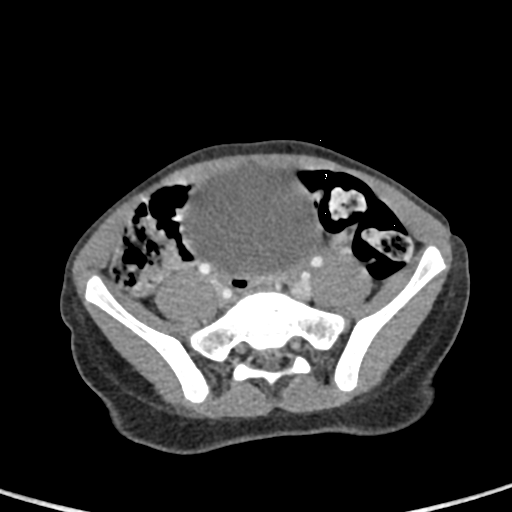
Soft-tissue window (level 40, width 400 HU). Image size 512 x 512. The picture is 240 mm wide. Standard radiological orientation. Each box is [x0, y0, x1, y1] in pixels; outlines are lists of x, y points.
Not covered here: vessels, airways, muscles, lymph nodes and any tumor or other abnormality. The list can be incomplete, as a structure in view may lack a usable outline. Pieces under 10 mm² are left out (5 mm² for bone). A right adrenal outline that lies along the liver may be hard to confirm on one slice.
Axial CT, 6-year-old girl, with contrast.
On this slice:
[{"structure": "large intestine", "location": ["outline 141,200 146,201 151,226 168,246 174,266 146,298 136,299 114,284 109,276 109,263 130,212", "outline 228,275 257,279 272,279 283,277 283,279 278,283 257,286 247,292 238,292 231,289 227,284 225,279", "outline 316,167 349,172 366,182 385,200 407,227 415,243 413,255 405,267 381,281 372,277 355,256 329,245 312,199 294,173 301,168"]},
{"structure": "small intestine", "location": ["outline 192,181 199,183 185,206 182,227 187,243 201,262 192,267 178,270 175,268 172,249 154,228 149,213 147,194 163,184"]},
{"structure": "urinary bladder", "location": ["outline 252,164 290,173 307,194 319,229 312,255 298,267 272,277 239,275 212,266 194,250 184,228 186,209 202,183 220,173"]},
{"structure": "bones", "location": ["outline 93,276 100,279 111,296 135,319 158,332 171,336 181,344 207,386 208,391 202,401 193,402 184,395 182,385 175,372 150,343 98,305 86,299 86,286", "outline 260,292 283,294 311,308 338,315 343,319 343,327 326,349 315,347 301,335 291,336 279,347 263,349 257,349 242,340 231,347 222,360 216,360 192,346 191,337 196,332 224,316 240,300", "[234, 364, 280, 382]", "[289, 357, 309, 373]", "outline 430,246 438,250 445,267 429,279 377,331 361,359 356,385 350,390 340,389 335,381 335,371 356,324 361,319 382,309 404,289 415,273 424,252"]},
{"structure": "skin surface", "location": ["outline 271,139 316,144 394,180 435,208 463,244 469,265 467,308 439,371 429,403 409,425 384,434 285,436 193,455 167,453 136,443 115,426 74,362 60,306 64,271 70,253 83,233 109,207 178,158 207,146"]}]